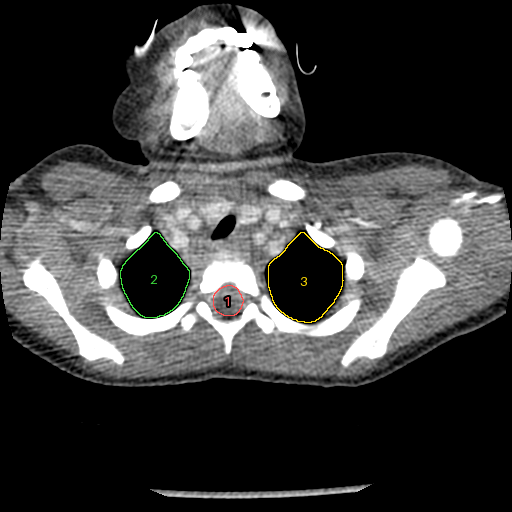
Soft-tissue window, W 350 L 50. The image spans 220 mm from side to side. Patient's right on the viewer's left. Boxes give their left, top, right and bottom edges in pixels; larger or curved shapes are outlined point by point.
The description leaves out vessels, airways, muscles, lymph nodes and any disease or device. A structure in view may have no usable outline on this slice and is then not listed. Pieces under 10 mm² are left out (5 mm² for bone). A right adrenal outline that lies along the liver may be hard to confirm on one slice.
Axial CT, female aged 3, IV and oral contrast given.
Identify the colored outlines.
1: spinal canal
2: right lung
3: left lung
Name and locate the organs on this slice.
[{"structure": "right lung", "location": ["outline (154, 232) (160, 234) (187, 267) (189, 279) (183, 296) (172, 310) (157, 317) (144, 317) (132, 307) (124, 293) (120, 270) (125, 261)"]},
{"structure": "spinal canal", "location": ["outline (226, 285) (232, 285) (236, 287) (243, 299) (241, 308) (234, 315) (223, 315) (217, 312) (213, 306) (214, 293) (219, 288)"]},
{"structure": "left lung", "location": ["outline (300, 232) (304, 232) (319, 247) (332, 253) (342, 264) (343, 280) (338, 295) (322, 316) (311, 322) (297, 321) (281, 312) (274, 304) (268, 287) (269, 263)"]},
{"structure": "bones", "location": ["outline (36, 260) (39, 261) (56, 281) (69, 314) (90, 333) (112, 344) (123, 358) (121, 363) (106, 357) (98, 357) (91, 360) (79, 352) (77, 340) (65, 320) (42, 295) (30, 289) (24, 282) (23, 276) (25, 270)", "left=97, top=258, right=116, bottom=288", "outline (187, 302) (190, 302) (191, 304) (182, 315) (182, 317) (183, 318) (191, 314) (195, 318) (189, 329) (184, 329) (180, 319) (173, 326) (167, 329) (154, 331) (143, 335) (128, 333) (117, 326) (110, 318) (106, 309) (107, 306) (110, 305) (128, 315) (137, 318) (156, 319) (166, 316)", "left=126, top=226, right=151, bottom=248", "left=150, top=181, right=179, bottom=202", "outline (224, 27) (230, 27) (238, 33) (250, 31) (256, 40) (250, 46) (242, 47) (233, 42) (229, 43) (222, 37) (217, 37) (212, 42) (203, 44) (199, 49) (189, 54) (190, 64) (180, 71) (189, 70) (194, 73) (196, 84) (205, 94) (207, 110) (205, 121) (196, 133) (180, 140) (174, 137) (171, 132) (174, 110) (180, 97) (181, 88) (178, 83) (180, 77) (176, 74) (178, 69) (175, 63) (176, 54) (191, 37) (195, 37) (204, 30) (216, 32)", "outline (263, 296) (265, 296) (286, 318) (307, 327) (298, 332) (287, 332) (279, 330) (275, 325) (270, 332) (266, 333) (257, 324) (256, 320) (251, 318) (232, 336) (230, 349) (227, 352) (226, 344) (222, 335) (196, 310) (197, 305) (200, 302) (204, 302) (207, 304) (211, 316) (215, 320) (229, 323) (239, 320) (245, 308) (250, 303) (253, 303) (256, 305) (258, 311) (268, 318) (268, 314) (261, 306) (261, 299)", "outline (226, 260) (231, 262) (240, 261) (251, 269) (255, 277) (255, 282) (258, 289) (257, 295) (252, 295) (242, 291) (232, 281) (224, 282) (215, 291) (207, 293) (202, 292) (200, 289) (200, 284) (203, 279) (202, 277) (204, 271) (214, 261) (223, 262)", "outline (246, 50) (253, 51) (257, 54) (257, 62) (261, 71) (269, 78) (275, 96) (278, 99) (279, 111) (273, 117) (266, 117) (259, 114) (242, 95) (239, 81) (241, 70) (246, 64) (246, 61) (242, 57) (242, 54)", "left=269, top=180, right=304, bottom=200", "left=306, top=225, right=334, bottom=247", "outline (353, 300) (359, 301) (358, 308) (355, 315) (343, 329) (327, 335) (312, 335) (309, 333)", "outline (417, 257) (421, 257) (436, 267) (443, 274) (445, 283) (440, 287) (428, 290) (399, 321) (393, 329) (382, 355) (373, 358) (365, 355) (357, 356) (347, 365) (344, 365) (342, 360) (349, 348) (388, 310) (401, 274) (414, 263)", "left=346, top=252, right=364, bottom=279", "outline (445, 219) (455, 221) (461, 231) (461, 242) (455, 253) (452, 255) (438, 254) (433, 250) (429, 242) (431, 228) (438, 221)"]},
{"structure": "skin surface", "location": ["outline (207, 1) (240, 2) (263, 17) (281, 39) (297, 77) (305, 122) (303, 147) (310, 157) (329, 160) (380, 152) (424, 154) (451, 163) (491, 183) (501, 192) (510, 206) (510, 211) (507, 211) (511, 230) (510, 302) (495, 319) (387, 376) (347, 387) (239, 379) (149, 387) (105, 385) (55, 367) (17, 339) (1, 304) (4, 300) (0, 281) (0, 229) (4, 211) (1, 207) (12, 185) (37, 162) (69, 146) (91, 145) (118, 154) (125, 153) (128, 148) (116, 130) (113, 111) (131, 54) (156, 30)"]}]